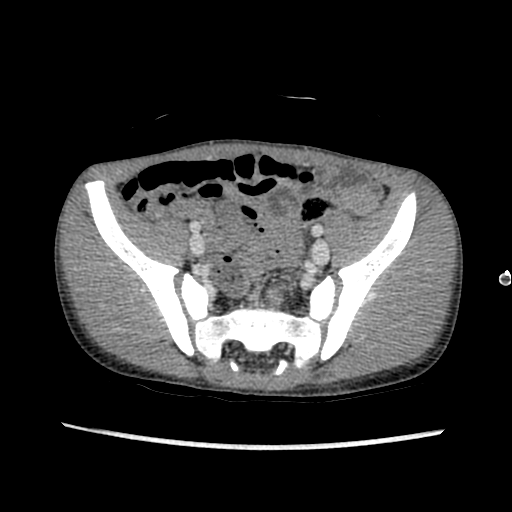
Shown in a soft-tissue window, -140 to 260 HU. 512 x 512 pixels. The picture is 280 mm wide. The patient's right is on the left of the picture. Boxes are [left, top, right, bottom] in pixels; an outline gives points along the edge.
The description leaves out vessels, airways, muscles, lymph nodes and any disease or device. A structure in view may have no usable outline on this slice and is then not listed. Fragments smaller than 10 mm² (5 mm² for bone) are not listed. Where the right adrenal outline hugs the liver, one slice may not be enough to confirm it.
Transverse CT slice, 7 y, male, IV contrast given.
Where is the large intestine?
Outline 285,273 291,277 291,281 284,289 283,301 278,306 274,306 268,302 266,297 266,291 271,283 277,280; outline 311,194 318,194 324,196 334,201 337,204 337,207 331,214 323,219 307,226 303,226 297,219 296,207 299,200; about 4.4 cm² on this slice.
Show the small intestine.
Outline 247,152 260,152 297,164 355,168 376,179 383,187 383,194 379,205 366,214 348,210 324,192 300,194 293,202 291,217 303,232 301,258 271,267 244,295 231,297 223,293 214,281 206,261 202,227 196,219 144,219 125,205 118,188 130,174 162,160 215,159; about 56.7 cm² on this slice.
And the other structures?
- Skeleton: outline 96,180 104,183 112,213 124,235 148,258 171,265 178,270 173,276 173,286 186,319 193,348 191,355 184,352 174,341 145,282 111,249 98,231 85,186 88,182; outline 187,273 201,286 206,286 206,293 208,295 208,304 206,307 207,313 203,318 198,320 193,320 191,318 184,303 184,300 181,296 182,282 184,275; outline 244,309 282,312 296,318 309,318 320,325 318,351 298,366 296,347 287,341 278,341 267,350 257,351 249,350 238,339 227,338 221,343 217,358 209,358 198,349 195,337 197,322; [232, 364, 236, 369]; [275, 360, 286, 374]; outline 411,193 415,196 416,211 407,243 371,284 342,344 332,355 322,359 321,350 333,313 319,321 310,316 310,297 314,288 327,276 332,279 335,295 331,311 334,312 343,287 338,272 365,257 378,245 391,227 401,203
- Outer skin contour: outline 223,139 300,144 333,150 410,168 429,178 439,188 459,229 462,285 451,337 428,370 408,381 357,393 325,397 266,397 135,379 110,371 87,354 64,316 54,267 56,226 71,186 84,170 101,162 158,156 192,144